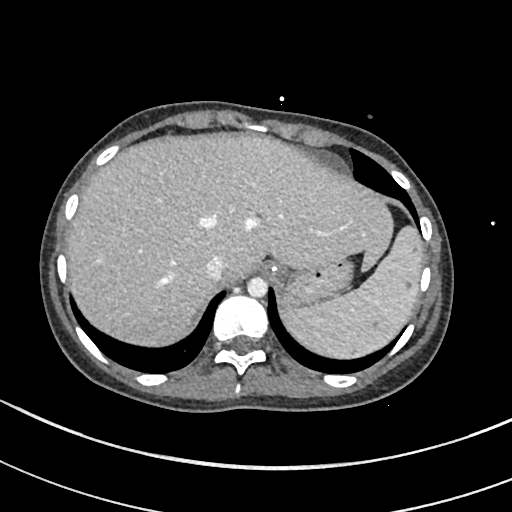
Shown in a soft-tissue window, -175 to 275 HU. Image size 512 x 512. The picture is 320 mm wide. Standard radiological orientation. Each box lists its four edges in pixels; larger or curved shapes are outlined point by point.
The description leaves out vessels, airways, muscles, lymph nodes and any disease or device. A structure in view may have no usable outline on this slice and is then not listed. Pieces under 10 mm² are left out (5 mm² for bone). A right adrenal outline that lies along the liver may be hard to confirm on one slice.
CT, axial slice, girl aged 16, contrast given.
Outlined structures:
- Spinal canal: left=231, top=335, right=251, bottom=354
- Right lung: outline (219, 294) (222, 296) (215, 307) (211, 327) (197, 354) (182, 367) (160, 373) (133, 369) (108, 356) (82, 328) (74, 311) (75, 308) (77, 309) (89, 325) (118, 342) (140, 348) (167, 348) (187, 338) (196, 329) (208, 306)
- Left lung: outline (271, 293) (275, 300) (275, 309) (279, 321) (286, 332) (300, 346) (312, 354) (330, 360) (356, 360) (364, 358) (379, 350) (383, 350) (386, 347) (387, 350) (370, 365) (348, 373) (329, 373) (308, 367) (295, 359) (287, 351) (274, 332) (268, 316) (268, 301); outline (353, 150) (360, 152) (379, 165) (393, 179) (394, 182) (405, 191) (414, 208) (414, 214) (412, 214) (410, 210) (396, 197) (377, 191) (362, 183) (354, 176) (354, 162) (351, 153)
- Heart: outline (299, 144) (319, 148) (337, 154) (345, 162) (351, 175) (346, 175) (321, 162) (302, 149) (300, 149) (298, 147)
- Esophagus: left=260, top=260, right=283, bottom=280
- Liver: outline (217, 136) (272, 138) (357, 182) (388, 209) (393, 224) (389, 243) (364, 271) (360, 269) (365, 249) (307, 269) (290, 267) (268, 253) (253, 265) (219, 281) (194, 313) (187, 332) (169, 344) (141, 345) (102, 331) (78, 307) (70, 288) (66, 261) (66, 243) (72, 220) (90, 178) (116, 154) (143, 142)
- Spleen: outline (409, 225) (415, 228) (419, 239) (419, 281) (411, 311) (390, 340) (363, 355) (338, 358) (312, 351) (288, 331) (280, 314) (282, 308) (308, 307) (354, 290) (376, 270) (391, 251) (399, 231)
- Stomach: left=279, top=259, right=353, bottom=306
- Skeleton: left=57, top=255, right=66, bottom=281; left=65, top=195, right=78, bottom=219; outline (77, 327) (95, 345) (101, 355) (106, 360) (106, 362) (98, 359) (81, 342) (76, 331); left=96, top=146, right=117, bottom=164; left=137, top=374, right=166, bottom=386; left=214, top=296, right=267, bottom=340; outline (222, 350) (233, 351) (239, 356) (243, 356) (255, 350) (261, 350) (265, 355) (265, 359) (263, 361) (253, 361) (240, 374) (238, 373) (236, 367) (232, 363) (227, 361) (217, 362) (215, 360) (216, 356); left=248, top=126, right=266, bottom=131; left=324, top=375, right=355, bottom=387; outline (410, 325) (413, 326) (411, 335) (397, 351) (391, 354) (398, 340) (407, 327); left=392, top=171, right=409, bottom=189; left=420, top=217, right=431, bottom=240; left=420, top=268, right=430, bottom=290
- Outer skin contour: outline (196, 100) (277, 108) (358, 126) (388, 144) (423, 185) (437, 207) (447, 234) (453, 262) (453, 300) (439, 348) (427, 366) (404, 387) (370, 403) (328, 411) (256, 408) (181, 413) (148, 407) (107, 391) (81, 373) (64, 354) (48, 322) (40, 289) (42, 236) (60, 187) (78, 161) (123, 120) (155, 106)